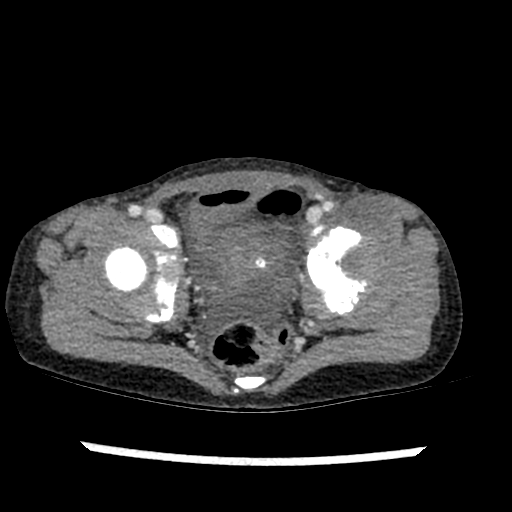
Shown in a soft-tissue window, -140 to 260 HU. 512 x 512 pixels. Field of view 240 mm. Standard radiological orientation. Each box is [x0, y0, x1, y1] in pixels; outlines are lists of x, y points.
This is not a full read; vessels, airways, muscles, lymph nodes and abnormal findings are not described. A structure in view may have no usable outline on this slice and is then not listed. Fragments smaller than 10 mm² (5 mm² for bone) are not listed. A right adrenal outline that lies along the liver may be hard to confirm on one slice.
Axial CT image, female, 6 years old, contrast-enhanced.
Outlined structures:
- Right proximal femur: [105, 246, 147, 291]
- Urinary bladder: outline 230,187 251,189 255,194 246,208 223,223 225,226 267,225 281,232 285,267 280,278 267,287 244,292 210,287 199,279 194,269 185,231 186,205 196,194
- Rectum: outline 235,318 253,320 269,333 281,321 291,324 292,344 283,362 269,373 253,376 231,375 216,368 207,358 208,338 217,326
- Large intestine: [252, 186, 306, 219]
- Other bones: outline 160,277 162,277 166,282 175,282 176,284 172,308 173,312 171,317 167,320 150,321 146,318 148,315 156,314 159,316 161,314 161,308 167,307 163,302 158,302 157,294 155,292 156,284; [151, 225, 177, 247]; [155, 252, 175, 269]; [235, 377, 264, 388]; outline 338,226 357,232 361,238 356,245 347,249 339,260 335,261 335,264 348,278 359,282 364,281 366,284 363,287 364,290 357,293 358,300 352,309 342,314 329,309 324,301 323,292 313,283 307,268 307,256 310,249 315,247 324,236 327,236 330,230
- Skin surface: outline 228,157 268,158 306,166 400,196 430,218 453,261 462,309 457,345 438,374 410,387 276,411 250,412 154,401 51,373 24,357 8,319 4,292 16,249 35,224 73,204 136,186 180,166